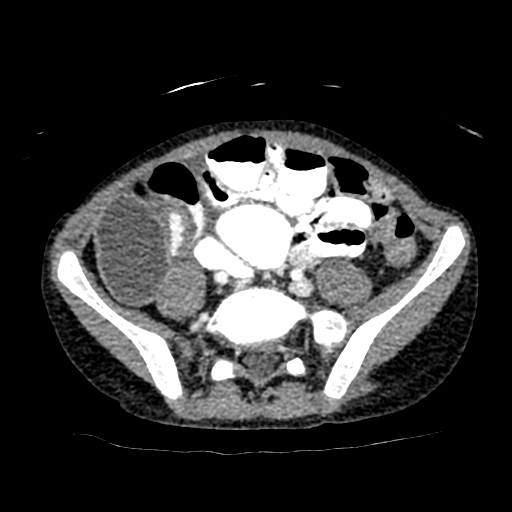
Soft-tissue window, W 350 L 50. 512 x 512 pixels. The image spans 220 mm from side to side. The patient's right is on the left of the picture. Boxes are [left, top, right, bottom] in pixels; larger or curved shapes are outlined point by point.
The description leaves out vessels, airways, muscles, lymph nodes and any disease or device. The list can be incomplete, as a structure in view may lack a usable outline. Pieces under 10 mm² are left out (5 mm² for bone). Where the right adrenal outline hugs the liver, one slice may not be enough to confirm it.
Axial CT, boy aged 7, with intravenous contrast.
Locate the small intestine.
Outline 243,134 264,136 322,156 335,194 361,200 368,206 372,221 365,230 367,245 361,255 355,258 328,255 311,269 288,263 251,279 237,278 220,269 207,269 189,259 168,263 166,224 146,176 161,163 191,159 224,140.
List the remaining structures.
- Large intestine: outline 139,177 146,182 161,214 166,240 165,263 155,297 144,304 127,305 117,301 104,283 96,255 95,231 109,199; outline 332,154 351,157 374,174 393,196 390,205 401,210 413,222 417,251 409,264 401,267 389,266 384,258 384,247 369,241 367,232 374,224 370,204 359,197 337,193 327,164 327,157
- Skeleton: outline 65,252 72,252 75,255 90,286 110,309 128,322 154,333 164,340 175,364 181,387 181,393 174,399 165,395 156,385 135,344 118,327 72,292 59,279 58,265; outline 254,288 273,289 280,292 302,306 305,316 297,320 280,336 245,343 236,343 220,331 216,329 212,331 208,328 210,319 225,299 236,292; [212, 360, 233, 380]; [287, 358, 304, 374]; [311, 310, 346, 346]; outline 452,226 460,229 464,239 458,255 433,281 381,327 344,393 338,398 327,395 324,390 328,378 351,336 365,322 394,306 415,286 431,263 448,228
- Outer skin contour: outline 267,120 305,121 340,134 393,166 425,194 451,208 466,221 477,251 478,295 465,348 450,374 425,398 400,411 370,419 303,429 212,430 172,426 135,416 95,388 78,371 55,334 41,289 42,259 48,237 57,222 97,184 161,142 209,124